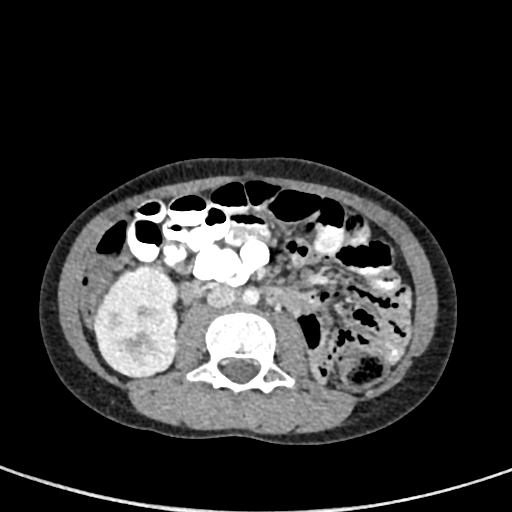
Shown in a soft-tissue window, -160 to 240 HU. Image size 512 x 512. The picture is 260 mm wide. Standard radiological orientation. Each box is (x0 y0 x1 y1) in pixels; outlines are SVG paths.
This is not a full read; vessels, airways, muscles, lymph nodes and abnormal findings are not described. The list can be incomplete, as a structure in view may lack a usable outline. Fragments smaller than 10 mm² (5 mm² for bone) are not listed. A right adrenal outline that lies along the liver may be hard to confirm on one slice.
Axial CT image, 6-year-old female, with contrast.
On this slice:
[{"structure": "small bowel", "location": ["outline M246 178L269 180L338 200L365 216L393 245L395 265L410 285L413 297L411 337L405 352L394 365L369 349L352 346L335 355L327 382L320 383L310 371L303 336L290 311L279 303L264 301L262 290L268 286L286 285L298 290L337 286L345 275L334 264L294 267L279 247L272 246L269 261L258 267L241 285L232 286L178 275L170 267L142 263L135 257L127 236L130 217L139 203L151 198L204 192Z"], "area": "area 75.8 cm²"},
{"structure": "large bowel", "location": ["outline M121 216L127 219L126 244L136 263L116 278L100 300L92 317L90 330L78 304V286L82 269L96 239L112 221Z", "(336 348 390 391)"], "area": "area 13.0 cm²"},
{"structure": "right kidney", "location": ["outline M143 265L162 272L177 290L171 307L176 315L174 355L161 371L131 376L116 370L102 355L94 317L101 301L120 276Z"], "area": "area 18.8 cm²"},
{"structure": "bone", "location": ["outline M237 312L255 314L271 326L275 338L272 363L293 379L290 387L277 385L267 392L259 388L234 391L225 386L216 388L209 381L187 378V374L207 364L211 359L206 343V333L211 323L220 316Z with a hole M230 356L252 357L261 364V369L246 384L234 383L216 367L221 358Z"]},
{"structure": "body surface (skin)", "location": ["outline M212 157L297 158L324 164L385 192L426 226L439 244L451 271L456 295V324L445 367L433 389L415 408L381 429L352 439L293 445L244 437H173L137 429L98 413L65 386L50 361L40 327L42 279L58 240L81 212L129 180L173 162Z"]}]